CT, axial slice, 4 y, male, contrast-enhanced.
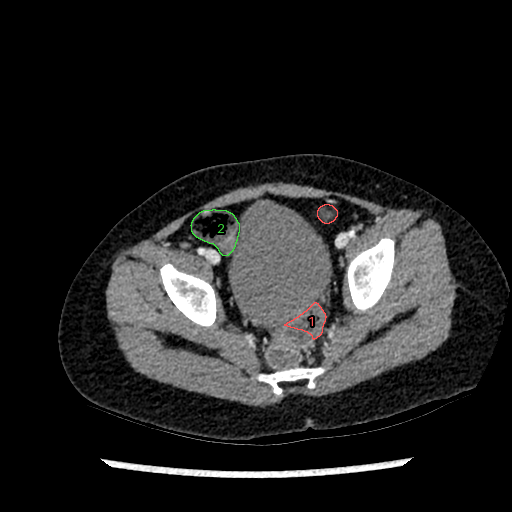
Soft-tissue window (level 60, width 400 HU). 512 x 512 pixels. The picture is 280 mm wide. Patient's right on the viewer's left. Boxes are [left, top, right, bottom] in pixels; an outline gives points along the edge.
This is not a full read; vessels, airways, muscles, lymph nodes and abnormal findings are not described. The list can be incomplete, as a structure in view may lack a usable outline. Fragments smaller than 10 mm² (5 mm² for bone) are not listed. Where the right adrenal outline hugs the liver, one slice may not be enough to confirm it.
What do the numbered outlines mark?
1: large bowel
2: small bowel
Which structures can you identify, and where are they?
Small bowel: outline 212,209 226,210 232,213 239,223 239,232 235,246 228,255 222,255 212,243 196,237 191,231 190,225 193,218 203,210
Bladder: outline 260,199 278,202 303,217 323,241 331,261 331,278 325,289 304,310 275,327 257,326 244,318 228,275 240,236 242,215
Rectum: outline 280,326 305,332 312,340 311,345 304,354 301,362 295,367 284,370 272,368 267,363 265,358 265,351 270,336
Large bowel: outline 314,302 318,303 326,316 322,327 322,332 319,336 313,339 312,336 306,331 284,325 305,311; [317, 204, 337, 223]
Bone: outline 168,263 179,272 185,273 196,280 206,282 212,288 216,299 216,317 211,325 204,326 192,321 180,311 170,299 161,280 160,273 160,269; outline 296,368 321,368 323,369 323,371 313,378 312,381 314,383 314,386 311,388 308,387 310,380 307,377 300,377 293,380 283,379 277,381 276,384 281,389 281,393 279,394 273,391 273,387 269,383 258,378 260,375 268,376 276,372; outline 383,238 389,238 393,241 394,262 390,279 378,300 370,307 362,310 356,307 352,300 347,278 348,268 358,255 375,246
Body surface (skin): outline 293,154 338,156 397,176 450,206 479,233 510,284 510,296 493,349 477,381 462,393 379,421 341,429 247,440 217,440 171,433 100,409 84,398 64,369 58,332 68,290 83,263 105,235 148,197 186,174 219,164